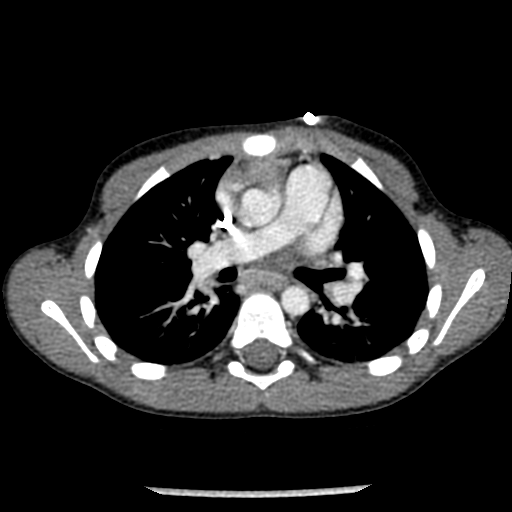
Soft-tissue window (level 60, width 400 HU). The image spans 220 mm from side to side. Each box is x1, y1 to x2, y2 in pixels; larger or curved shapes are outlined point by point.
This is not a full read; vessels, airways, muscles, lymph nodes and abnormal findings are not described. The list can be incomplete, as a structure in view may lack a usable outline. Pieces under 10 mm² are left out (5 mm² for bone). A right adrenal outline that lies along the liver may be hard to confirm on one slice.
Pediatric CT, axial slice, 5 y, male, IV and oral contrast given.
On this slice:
Right lung: outline [224, 155, 229, 156, 231, 162, 216, 191, 221, 218, 212, 225, 206, 239, 192, 246, 190, 254, 193, 272, 200, 280, 222, 268, 235, 268, 235, 290, 240, 300, 235, 319, 223, 341, 194, 362, 165, 365, 138, 359, 111, 339, 96, 312, 93, 280, 104, 241, 126, 209, 150, 188, 194, 160]
Thymus: outline [283, 158, 287, 158, 290, 161, 287, 167, 270, 175, 245, 183, 237, 192, 233, 207, 227, 207, 225, 209, 220, 207, 216, 195, 223, 176, 230, 168, 242, 162]
Esophagus: outline [252, 269, 267, 270, 279, 274, 286, 277, 288, 279, 288, 282, 284, 287, 279, 290, 266, 290, 256, 287, 247, 283, 244, 279, 244, 273, 247, 270]
Vertebral canal: outline [259, 341, 270, 343, 277, 349, 278, 353, 275, 362, 271, 366, 263, 370, 253, 369, 249, 365, 247, 359, 248, 349, 254, 343]
Left lung: outline [325, 157, 345, 164, 391, 201, 415, 234, 423, 258, 427, 294, 412, 330, 400, 342, 372, 357, 347, 359, 325, 355, 308, 344, 298, 331, 299, 322, 310, 312, 330, 326, 353, 320, 354, 302, 368, 281, 363, 263, 347, 257, 337, 245, 345, 215, 340, 191, 324, 162]
Bone: outline [46, 300, 51, 300, 61, 310, 65, 318, 83, 343, 97, 358, 98, 360, 96, 362, 92, 361, 89, 358, 74, 337, 59, 322, 42, 311, 41, 305]; x1=80 y1=296 x2=94 y2=327; x1=85 y1=242 x2=101 y2=277; x1=95 y1=336 x2=116 y2=360; x1=132 y1=363 x2=164 y2=379; outline [161, 167, 163, 167, 168, 173, 168, 175, 155, 183, 141, 195, 137, 196, 146, 181]; outline [286, 360, 290, 361, 293, 364, 291, 372, 286, 376, 271, 382, 263, 389, 252, 381, 244, 379, 242, 377, 235, 376, 230, 372, 228, 367, 228, 365, 231, 362, 238, 362, 247, 374, 253, 376, 268, 376, 275, 374, 278, 371, 279, 365]; outline [254, 294, 267, 295, 278, 304, 285, 329, 291, 341, 285, 347, 270, 341, 266, 337, 256, 337, 239, 348, 233, 345, 232, 340, 238, 324, 241, 308, 244, 302]; outline [258, 135, 271, 136, 275, 140, 275, 146, 270, 152, 263, 155, 249, 154, 245, 151, 243, 143, 247, 138]; x1=297 y1=349 x2=314 y2=362; outline [359, 158, 373, 173, 381, 187, 377, 186, 352, 166]; x1=368 y1=356 x2=401 y2=375; x1=407 y1=329 x2=428 y2=353; x1=418 y1=229 x2=435 y2=267; x1=427 y1=285 x2=441 y2=317; outline [477, 269, 481, 269, 484, 272, 483, 283, 458, 310, 441, 341, 435, 344, 434, 341, 437, 338, 446, 320, 460, 298, 470, 276]
Body surface (skin): outline [315, 114, 344, 118, 390, 138, 413, 159, 445, 205, 510, 236, 511, 282, 507, 300, 510, 304, 497, 327, 480, 344, 408, 396, 371, 412, 323, 419, 197, 420, 153, 415, 123, 405, 59, 373, 20, 340, 1, 303, 2, 275, 25, 251, 64, 234, 80, 220, 98, 178, 117, 156, 140, 142, 185, 128, 265, 122, 297, 116, 302, 116, 312, 125, 317, 119]